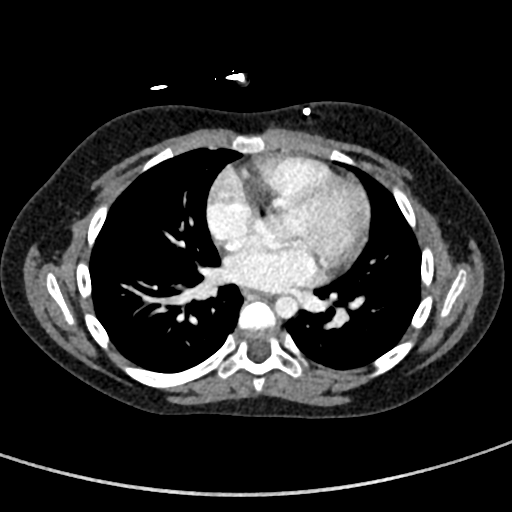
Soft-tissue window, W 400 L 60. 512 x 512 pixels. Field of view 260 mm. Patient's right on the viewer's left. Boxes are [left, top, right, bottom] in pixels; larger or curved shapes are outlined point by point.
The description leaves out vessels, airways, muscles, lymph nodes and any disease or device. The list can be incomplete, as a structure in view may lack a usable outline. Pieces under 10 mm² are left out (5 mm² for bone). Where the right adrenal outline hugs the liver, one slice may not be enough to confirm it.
Transverse CT slice, 5-year-old girl, contrast given.
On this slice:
Right lung: outline 200,148 233,150 239,154 216,175 205,201 205,221 219,264 209,266 197,262 196,271 202,277 200,281 194,285 174,284 172,287 176,292 171,295 158,297 134,291 145,302 159,305 154,313 173,309 178,323 186,321 194,326 198,319 191,311 193,306 216,297 221,287 236,286 242,302 232,331 208,357 181,371 154,371 122,354 96,315 90,258 117,198 149,169 with a hole 166,232 183,239 186,248 178,248 166,237
Heart: outline 262,153 297,155 333,163 350,172 363,188 370,208 367,240 353,262 335,280 301,292 277,293 250,287 228,271 210,232 208,194 230,162 241,156
Esophagus: [240, 287, 258, 296]
Spinal canal: [248, 340, 269, 361]
Left lung: outline 363,175 374,179 391,194 413,232 421,255 419,302 404,333 390,349 364,365 336,369 306,355 292,338 286,323 305,311 326,315 329,318 323,325 326,330 338,329 350,319 350,313 363,304 363,295 342,301 335,291 322,298 317,293 347,272 368,242 371,205 361,181
Bones: outline 48,274 51,274 55,278 55,281 65,305 73,320 72,323 69,323 66,320 61,307 48,291; [76, 264, 90, 297]; outline 87,314 93,316 104,329 107,335 107,342 105,347 103,347 97,342 88,329 85,318; [88, 207, 106, 244]; outline 230,335 234,347 222,358 223,360 233,356 238,351 240,344 244,342 248,359 255,364 260,364 271,355 270,340 273,338 277,341 279,347 297,362 301,370 299,375 294,376 278,367 263,373 253,373 240,367 226,377 222,377 218,373 218,368 215,367 184,383 157,387 139,381 126,371 126,368 136,368 163,374 183,372 213,355; outline 167,148 171,150 172,155 170,157 162,159 144,169 144,166 150,160; [233, 137, 263, 151]; [239, 302, 275, 329]; [254, 378, 263, 390]; [285, 334, 298, 353]; [330, 150, 352, 163]; outline 408,342 411,344 411,346 406,354 398,362 390,368 380,373 376,373 379,368 375,362 380,357 395,347; [394, 190, 415, 225]; [412, 297, 431, 327]; [421, 249, 433, 284]; outline 460,270 463,270 467,274 468,280 455,297 447,314 443,316 441,314 444,308 446,298 456,278 455,276
Skin surface: outline 315,101 364,104 402,121 469,190 497,237 504,264 504,285 497,311 471,352 447,376 421,395 381,413 351,418 152,413 118,401 69,373 30,339 1,300 1,243 14,220 65,158 104,123 126,112 154,105 249,112